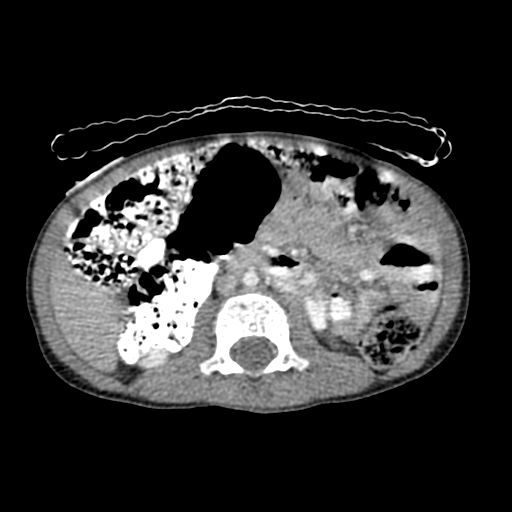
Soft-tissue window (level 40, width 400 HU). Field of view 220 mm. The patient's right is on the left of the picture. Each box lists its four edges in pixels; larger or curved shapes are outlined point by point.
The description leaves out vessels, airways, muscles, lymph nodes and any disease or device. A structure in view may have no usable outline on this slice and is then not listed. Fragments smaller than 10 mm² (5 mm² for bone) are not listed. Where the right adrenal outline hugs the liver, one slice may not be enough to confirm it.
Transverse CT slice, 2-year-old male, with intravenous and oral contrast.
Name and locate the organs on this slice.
- Liver: outline (57, 248) (63, 251) (78, 277) (106, 286) (122, 307) (115, 331) (116, 364) (112, 371) (98, 369) (83, 360) (69, 345) (58, 326) (49, 292) (50, 268)
- Small intestine: outline (288, 178) (311, 183) (348, 215) (365, 224) (405, 218) (419, 205) (424, 208) (435, 227) (442, 252) (439, 301) (425, 334) (417, 319) (402, 306) (375, 311) (356, 343) (331, 332) (321, 334) (310, 322) (306, 302) (299, 293) (272, 290) (254, 266) (234, 273) (225, 270) (226, 261) (231, 256) (256, 242) (261, 229) (282, 202)
- Large intestine: outline (234, 140) (282, 142) (363, 160) (392, 177) (409, 194) (413, 205) (407, 213) (366, 221) (349, 212) (310, 179) (301, 175) (285, 175) (281, 196) (255, 238) (221, 262) (214, 275) (213, 286) (195, 314) (186, 345) (174, 353) (166, 345) (152, 347) (135, 364) (127, 364) (118, 350) (125, 303) (110, 284) (76, 272) (64, 249) (66, 235) (85, 207) (127, 176) (190, 150); outline (391, 309) (399, 310) (409, 316) (418, 326) (422, 338) (419, 343) (409, 348) (406, 358) (402, 362) (377, 372) (361, 357) (359, 347) (366, 329) (374, 318) (381, 312)
- Right kidney: left=138, top=348, right=168, bottom=368
- Left kidney: left=329, top=338, right=340, bottom=350
- Bones: outline (246, 294) (269, 297) (282, 309) (288, 325) (291, 349) (307, 362) (304, 367) (300, 369) (296, 365) (291, 365) (285, 370) (264, 372) (277, 356) (278, 347) (264, 335) (248, 335) (240, 337) (228, 352) (230, 358) (243, 371) (223, 374) (217, 369) (208, 373) (201, 370) (201, 364) (212, 358) (216, 352) (215, 329) (218, 314) (230, 298)
- Skin surface: outline (258, 131) (315, 136) (398, 164) (442, 197) (462, 229) (470, 267) (465, 320) (448, 354) (423, 375) (381, 393) (273, 413) (218, 407) (144, 407) (97, 397) (64, 381) (50, 367) (40, 349) (26, 298) (26, 275) (32, 248) (58, 203) (91, 172) (153, 144) (187, 136) (238, 136)